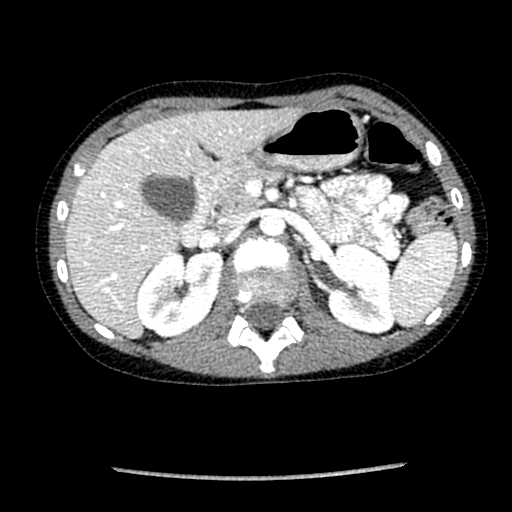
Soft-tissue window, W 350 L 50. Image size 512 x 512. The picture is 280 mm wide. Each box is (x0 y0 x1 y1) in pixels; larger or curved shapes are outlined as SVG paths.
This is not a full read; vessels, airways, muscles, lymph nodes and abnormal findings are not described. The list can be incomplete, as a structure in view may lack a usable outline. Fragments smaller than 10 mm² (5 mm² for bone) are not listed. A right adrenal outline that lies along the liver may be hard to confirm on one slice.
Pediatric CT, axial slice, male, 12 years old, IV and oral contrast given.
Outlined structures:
Vertebral canal: outline M258 304H272L278 308L280 311V318L274 325L270 327H258L249 321L247 317L248 310L252 306Z
Liver: outline M292 107L301 109L286 126L248 151L224 157L210 152L213 162L196 173L153 172L139 180V199L148 211L177 228L178 245L157 261L137 286L134 310L142 328L138 338L132 339L114 331L82 306L70 277L65 249L66 229L76 190L93 161L109 143L130 130L170 116L202 111Z; area 61.7 cm²
Gallbladder: outline M153 175L178 176L186 178L194 184L196 189V207L193 216L188 221L181 224L174 223L158 215L144 203L140 192V185L146 177Z; area 6.6 cm²
Spleen: outline M437 230L451 232L457 241V260L453 277L443 296L423 319L411 326L400 325L391 305L390 286L394 270L404 252L416 239Z; area 13.8 cm²
Stomach: outline M322 108L344 109L354 115L361 125V147L349 163L330 170L307 171L290 166L266 165L257 159L256 150L261 145L284 132L303 113Z; area 14.6 cm²
Pancreas: outline M249 168L277 171L281 172L283 176L276 180H268L259 177L249 178L244 183V190L250 196L258 198L263 202L248 211L224 215L215 222L207 225L211 196L215 188L230 175Z; area 5.8 cm²
Duodenum: outline M239 155H247L252 160L253 164L249 167L230 173L214 187L209 197L208 211L199 240L192 247L184 245L180 239V232L182 228L196 215L198 210L199 195L195 178L219 162Z; area 5.5 cm²
Small bowel: outline M368 172L389 177L391 191L403 192L408 198L404 214L394 225L399 243L396 260L387 259L377 250L360 243H328L304 214L295 196L294 188L297 186L317 188L322 181L335 176Z; area 19.8 cm²
Large bowel: outline M371 118L388 120L394 123L418 147L422 154V162L419 170L386 167L372 163L366 158L365 129Z; outline M430 195H437L447 203L453 214L455 226L454 228L439 227L415 235L406 226V217L411 209L415 207L422 199Z; area 10.9 cm²
Right kidney: outline M205 252H215L223 261L215 297L205 317L190 329L170 336H162L145 326L138 314L137 301L150 271L173 254H180L185 265L193 256Z; area 16.0 cm²
Left kidney: outline M344 244L357 245L374 252L389 268L388 294L393 323L385 331L367 332L355 329L340 322L330 311V291L335 288L342 290L346 286L333 267L336 249Z; area 13.3 cm²
Bone: (57 201 68 220); (57 260 67 281); (74 164 84 175); (94 324 113 338); outline M236 316L243 318L248 324L246 326L265 342L271 338L282 326V322L288 317L293 318L303 333L299 341L296 340L280 350L271 361L273 370L266 372L260 368L262 361L251 348L239 343L237 345H232L228 341V336Z; outline M259 237L266 241L268 239H272L285 247L288 254L285 269L260 265L249 270L239 272L236 270L234 265V256L236 251L249 238L256 240Z; (237 290 251 302); (425 308 441 324); (426 142 441 165); (451 188 462 208); (461 242 471 265)
Body surface (skin): outline M328 72L368 76L403 94L456 150L477 185L487 224V256L475 293L451 331L433 349L403 367L375 375L326 381L184 385L126 375L93 359L73 339L52 309L36 265V217L42 192L54 166L75 137L110 103L145 86L179 80L273 82Z